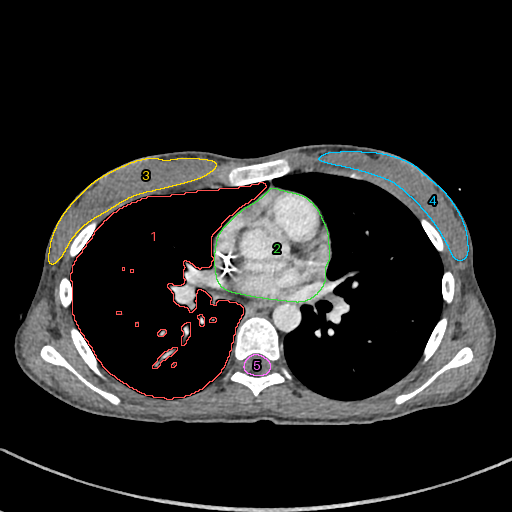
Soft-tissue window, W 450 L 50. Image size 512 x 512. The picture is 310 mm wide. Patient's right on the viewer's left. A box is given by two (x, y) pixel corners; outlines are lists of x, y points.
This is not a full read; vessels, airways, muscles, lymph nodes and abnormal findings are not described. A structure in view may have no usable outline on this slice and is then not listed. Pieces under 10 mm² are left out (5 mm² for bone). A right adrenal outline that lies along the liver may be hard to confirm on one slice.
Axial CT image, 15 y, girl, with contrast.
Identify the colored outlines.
1: right lung
2: heart
3: right breast
4: left breast
5: spinal canal
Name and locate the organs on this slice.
Spinal canal: (243, 354)-(270, 375)
Right lung: outline (259, 182) (265, 183) (266, 187) (230, 215) (212, 235) (211, 265) (199, 269) (185, 260) (184, 283) (167, 285) (173, 293) (173, 300) (190, 312) (196, 307) (198, 289) (211, 297) (211, 304) (228, 300) (243, 307) (221, 372) (202, 389) (172, 399) (145, 395) (110, 374) (96, 358) (72, 314) (72, 265) (94, 231) (119, 208) (147, 196) (237, 188) with a hole (187, 322) (190, 323) (190, 335) (182, 345) (181, 327) with a hole (173, 347) (177, 349) (153, 368) (157, 359)
Left lung: outline (309, 172) (362, 180) (396, 198) (417, 219) (443, 267) (441, 312) (419, 358) (400, 379) (361, 399) (335, 399) (314, 391) (292, 372) (284, 354) (284, 339) (301, 323) (304, 305) (310, 306) (317, 314) (316, 303) (327, 301) (331, 307) (325, 313) (325, 320) (336, 326) (341, 322) (350, 305) (335, 292) (335, 288) (360, 271) (353, 269) (336, 279) (328, 277) (332, 238) (322, 210) (307, 195) (281, 187) (278, 183) (284, 176) with a hole (319, 327) (322, 336) (317, 338) (313, 331)
Heart: outline (270, 188) (306, 197) (319, 211) (327, 229) (329, 260) (325, 267) (325, 281) (317, 294) (305, 301) (235, 293) (221, 287) (216, 279) (214, 252) (218, 234) (237, 213)
Esophagus: (250, 302)-(270, 316)
Right breast: outline (145, 158) (199, 158) (212, 160) (216, 166) (200, 178) (140, 193) (120, 202) (85, 224) (71, 239) (62, 256) (55, 263) (49, 263) (48, 253) (53, 232) (70, 204) (98, 178) (130, 162)
Left breast: outline (340, 151) (382, 153) (416, 166) (446, 193) (459, 212) (467, 235) (466, 257) (457, 260) (452, 256) (431, 219) (393, 182) (364, 171) (318, 159) (325, 153)
Bones: outline (46, 345) (51, 346) (86, 381) (98, 389) (114, 395) (119, 401) (116, 404) (112, 403) (84, 383) (66, 367) (46, 361) (40, 354) (42, 348); (59, 279)-(71, 306); outline (91, 224) (95, 225) (91, 235) (80, 250) (76, 254) (71, 255) (70, 248) (74, 240) (86, 227); outline (73, 329) (80, 334) (90, 349) (95, 359) (96, 367) (100, 374) (96, 373) (84, 361) (77, 350) (71, 336) (71, 331); (229, 160)-(289, 185); outline (236, 372) (240, 372) (255, 378) (264, 377) (273, 373) (277, 373) (284, 380) (280, 383) (274, 383) (269, 385) (262, 389) (257, 395) (254, 395) (253, 392) (246, 385) (234, 381) (231, 378); (235, 317)-(279, 360); (283, 370)-(291, 379); (349, 172)-(359, 178); outline (465, 347) (468, 347) (472, 352) (471, 361) (461, 366) (451, 367) (443, 371) (422, 390) (410, 398) (401, 403) (396, 402) (396, 398) (398, 396) (411, 393) (421, 387) (435, 373) (446, 365) (461, 349); outline (423, 220) (431, 225) (439, 234) (443, 244) (443, 248) (441, 250) (439, 250) (434, 245) (428, 236) (422, 225); outline (443, 319) (446, 320) (446, 327) (443, 336) (435, 351) (425, 360) (426, 345) (435, 327); (442, 272)-(454, 302)
Skin surface: outline (314, 144) (348, 144) (395, 154) (427, 174) (459, 210) (471, 238) (475, 277) (495, 330) (487, 369) (466, 396) (448, 405) (391, 419) (344, 425) (139, 421) (99, 415) (74, 407) (42, 388) (22, 369) (15, 353) (16, 333) (36, 291) (50, 235) (67, 206) (90, 183) (121, 164) (154, 154) (202, 151) (234, 158) (254, 158)